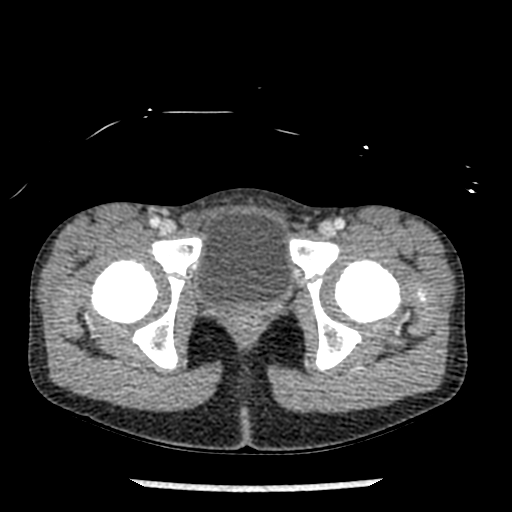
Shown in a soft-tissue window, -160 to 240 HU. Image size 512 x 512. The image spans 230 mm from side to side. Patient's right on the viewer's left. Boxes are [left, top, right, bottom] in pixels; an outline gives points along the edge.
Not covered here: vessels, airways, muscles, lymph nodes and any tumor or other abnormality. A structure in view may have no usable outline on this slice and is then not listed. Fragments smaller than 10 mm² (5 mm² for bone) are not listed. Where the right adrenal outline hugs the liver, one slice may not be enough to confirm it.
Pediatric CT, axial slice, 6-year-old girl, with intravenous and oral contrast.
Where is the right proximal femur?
Outline 118,262 137,264 150,276 152,281 154,301 140,317 134,320 120,321 109,318 100,312 92,301 95,282 108,267.
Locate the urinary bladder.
Outline 244,208 267,210 283,225 293,264 291,284 283,295 266,301 210,303 200,295 196,281 204,225 216,212.
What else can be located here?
- Rectum: outline 250,305 259,306 263,310 264,320 262,324 249,335 240,335 235,332 227,323 226,314 233,307
- Left proximal femur: outline 361,261 369,261 388,271 398,288 399,298 395,307 384,315 366,319 351,318 336,302 335,286 341,273 349,264
- Other bones: outline 171,275 178,279 182,279 184,283 179,293 172,330 177,361 174,367 163,368 150,359 132,338 137,330 158,320 168,310 171,303 171,286 168,276; outline 191,237 198,238 201,245 197,259 186,268 186,276 185,277 177,272 168,273 165,271 162,265 155,259 152,253 152,245 155,242 163,240 174,240; outline 293,239 305,239 315,242 328,242 334,244 338,248 337,257 322,274 316,273 310,278 306,279 305,272 292,259 290,252 290,242; outline 318,278 322,279 318,297 325,314 333,321 356,330 361,338 341,361 333,367 324,370 321,370 316,365 316,354 319,345 318,323 312,305 312,298 307,287 308,283 312,283
- Skin surface: outline 236,188 267,190 316,206 388,206 415,214 436,226 452,244 464,278 467,362 457,391 434,409 368,439 326,451 289,455 251,451 216,454 161,447 112,432 52,403 36,385 28,361 30,279 37,255 49,235 71,216 97,205 112,202 181,204